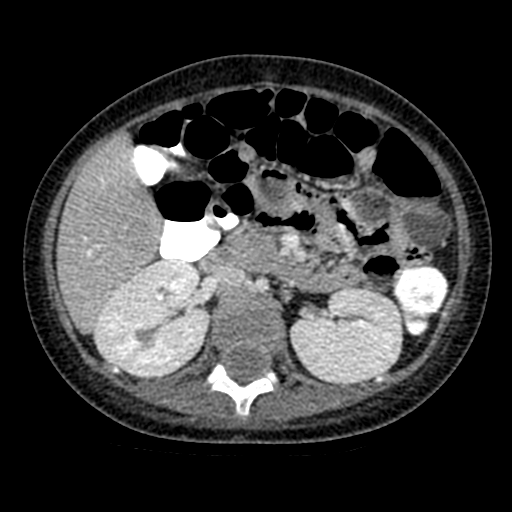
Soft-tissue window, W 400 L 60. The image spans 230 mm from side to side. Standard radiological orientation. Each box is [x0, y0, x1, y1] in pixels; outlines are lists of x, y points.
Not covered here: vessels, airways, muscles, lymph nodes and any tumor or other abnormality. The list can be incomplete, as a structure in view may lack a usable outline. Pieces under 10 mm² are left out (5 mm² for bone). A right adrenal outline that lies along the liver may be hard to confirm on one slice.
Pediatric CT, axial slice, 3 y, boy, with intravenous and oral contrast.
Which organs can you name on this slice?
Spinal canal, liver, pancreas, duodenum, small intestine, large intestine, right kidney and left kidney.
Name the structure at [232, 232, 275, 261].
Pancreas.
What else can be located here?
- Spinal canal: [224, 343, 266, 377]
- Liver: outline 122,134 130,139 135,176 160,216 159,240 152,259 128,275 102,300 91,330 84,334 72,321 58,284 56,245 59,221 72,186 83,168 98,150
- Duodenum: outline 220,248 234,250 248,256 255,262 292,266 319,275 327,275 341,268 354,265 359,270 360,278 353,285 328,292 314,293 302,290 271,272 261,274 230,263 221,264 209,271 203,270 200,266 200,260
- Small intestine: outline 256,85 313,92 391,122 411,137 437,168 447,194 450,228 437,257 428,264 406,265 392,288 381,292 362,285 363,269 359,263 316,252 301,244 296,233 263,231 250,226 257,211 252,186 240,179 219,191 188,164 189,153 182,142 182,135 186,123 205,112 205,102 210,95
- Large intestine: outline 193,101 201,102 204,110 188,120 181,130 181,143 187,153 186,164 218,194 234,183 245,183 253,194 254,212 191,262 163,258 159,253 163,216 136,172 132,138 138,124 164,110; outline 426,266 437,268 444,274 448,284 448,291 439,309 429,319 425,331 419,335 413,335 406,328 402,309 394,294 394,288 405,268
- Right kidney: outline 162,260 184,261 197,270 197,284 183,309 206,311 209,324 200,349 187,363 158,377 143,377 108,362 96,349 93,334 107,299 136,273
- Left kidney: outline 345,288 369,290 393,301 402,319 402,344 397,360 385,372 357,383 326,383 302,365 292,347 289,330 298,319 332,319 334,316 327,299 331,293
- Skeleton: [112, 367, 119, 373]; outline 218,365 221,365 225,370 226,375 240,387 245,387 256,380 266,377 269,373 272,373 274,375 276,385 271,390 256,395 249,404 246,414 240,413 236,408 235,400 229,394 215,390 209,384 208,378; [376, 375, 382, 381]
- Outer skin contour: outline 236,54 312,58 350,68 377,80 412,103 447,136 481,191 491,231 491,275 477,332 457,367 429,398 408,414 374,431 302,445 196,444 145,435 107,417 78,395 56,370 34,330 24,291 24,231 36,189 54,158 84,124 131,90 182,66